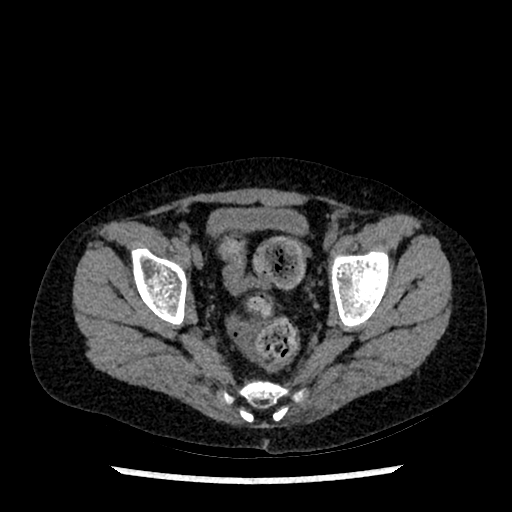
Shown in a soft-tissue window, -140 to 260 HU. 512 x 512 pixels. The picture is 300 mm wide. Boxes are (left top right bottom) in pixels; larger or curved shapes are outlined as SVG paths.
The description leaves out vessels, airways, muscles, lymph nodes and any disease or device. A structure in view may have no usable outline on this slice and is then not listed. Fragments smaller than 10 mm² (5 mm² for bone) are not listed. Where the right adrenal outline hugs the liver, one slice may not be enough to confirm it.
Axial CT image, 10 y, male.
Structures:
[{"structure": "large bowel", "location": ["outline M230 231L244 234L248 239L245 269L250 272L254 251L269 238L292 236L309 246L311 254L305 259V274L300 283L289 290L292 302L287 309H283L280 304L285 293L275 285L268 290L275 303L273 315L248 319L234 312L233 309L246 294L235 297L226 288L221 274L223 263L216 253L218 241Z"], "area": "area 19.1 cm²"},
{"structure": "bladder", "location": ["(206 207 308 238)"], "area": "area 8.2 cm²"},
{"structure": "rectum", "location": ["outline M229 314H235L246 321H264L276 316L290 319L297 327L299 334V346L293 360L277 371H269L261 367L249 358L230 336L225 325V319Z"], "area": "area 10.3 cm²"},
{"structure": "bone", "location": ["outline M139 248H144L154 256L176 264L183 272L185 277V299L183 318L179 323H172L161 318L146 304L140 295L134 278L132 258L133 251Z", "(224 394 232 402)", "(241 382 285 409)", "(241 411 252 421)", "(274 409 285 419)", "(294 390 303 401)", "outline M371 252H382L387 257L385 289L368 318L356 325H346L338 312L332 286L334 262L340 256H362Z"]},
{"structure": "body surface (skin)", "location": ["outline M257 156L308 160L381 182L420 205L467 241L479 264L487 309L483 354L467 385L439 407L381 433L330 449L283 454L205 447L167 439L70 407L52 397L39 382L32 366L30 323L44 272L64 238L104 206L167 174L191 166Z"]}]